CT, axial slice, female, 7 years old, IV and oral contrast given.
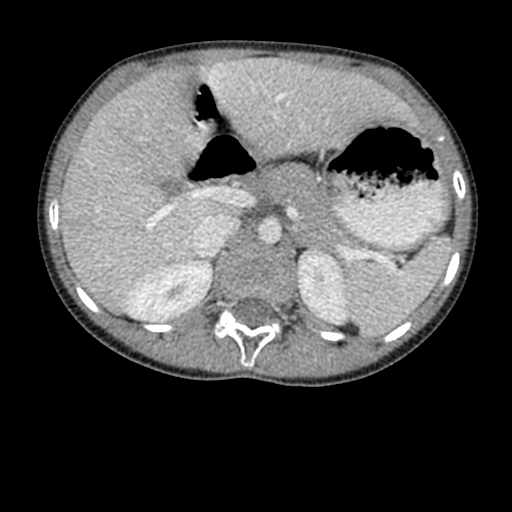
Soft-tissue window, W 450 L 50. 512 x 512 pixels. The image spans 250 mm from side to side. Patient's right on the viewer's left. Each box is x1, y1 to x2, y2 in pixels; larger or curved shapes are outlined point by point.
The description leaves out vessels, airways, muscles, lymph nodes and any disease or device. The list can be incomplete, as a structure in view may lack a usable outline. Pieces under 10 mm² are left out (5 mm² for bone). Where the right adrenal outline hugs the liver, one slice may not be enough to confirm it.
On this slice:
Vertebral canal: x1=235 y1=295 x2=271 y2=325
Liver: outline [248, 59, 269, 59, 287, 64, 302, 60, 357, 73, 396, 91, 408, 101, 420, 123, 410, 126, 398, 120, 358, 116, 319, 145, 252, 154, 200, 83, 195, 89, 193, 106, 195, 113, 211, 124, 212, 131, 186, 175, 191, 182, 237, 188, 247, 195, 251, 205, 240, 215, 213, 256, 181, 257, 144, 269, 131, 281, 123, 315, 110, 312, 93, 297, 73, 270, 62, 231, 64, 178, 86, 126, 109, 99, 144, 76, 189, 64]
Spleen: outline [442, 234, 449, 239, 449, 255, 439, 277, 426, 295, 393, 328, 378, 336, 363, 333, 351, 314, 349, 271, 367, 262, 392, 269, 401, 268]
Stomach: outline [376, 123, 397, 124, 423, 134, 433, 145, 449, 186, 451, 211, 447, 222, 427, 242, 412, 251, 382, 249, 349, 230, 328, 203, 318, 164, 290, 162, 268, 165, 265, 162, 266, 157, 287, 151, 326, 153]
Pancreas: outline [287, 165, 306, 167, 317, 175, 321, 194, 333, 218, 346, 232, 366, 244, 365, 247, 337, 242, 329, 251, 301, 244, 298, 238, 300, 211, 293, 201, 263, 202, 255, 193, 235, 181, 257, 170]
Duodenum: x1=191 y1=134 x2=255 y2=181
Right kidney: outline [186, 260, 206, 262, 211, 274, 207, 291, 193, 306, 177, 315, 156, 320, 139, 319, 128, 313, 130, 295, 139, 278, 159, 267]
Left kidney: outline [311, 249, 332, 256, 345, 276, 350, 317, 342, 323, 332, 323, 322, 319, 314, 314, 302, 299, 299, 288, 298, 259, 301, 253]
Bone: x1=49 y1=201 x2=58 y2=228; x1=77 y1=287 x2=97 y2=311; x1=148 y1=324 x2=170 y2=332; outline [224, 312, 228, 312, 238, 323, 243, 324, 251, 330, 265, 325, 271, 326, 275, 323, 277, 324, 278, 331, 275, 333, 273, 338, 260, 348, 253, 360, 252, 365, 244, 365, 242, 363, 241, 348, 233, 337, 228, 334, 223, 337, 219, 337, 216, 334, 216, 325, 220, 321, 220, 318]; x1=321 y1=331 x2=342 y2=340; x1=385 y1=322 x2=410 y2=341; x1=443 y1=253 x2=459 y2=284; x1=453 y1=171 x2=465 y2=198
Body surface (skin): outline [209, 40, 301, 42, 379, 56, 413, 76, 455, 129, 467, 154, 477, 191, 477, 234, 471, 266, 459, 296, 443, 321, 420, 345, 393, 364, 361, 379, 316, 387, 254, 379, 177, 377, 140, 365, 102, 344, 77, 322, 56, 292, 40, 248, 37, 208, 46, 156, 64, 117, 87, 87, 117, 62, 156, 48]